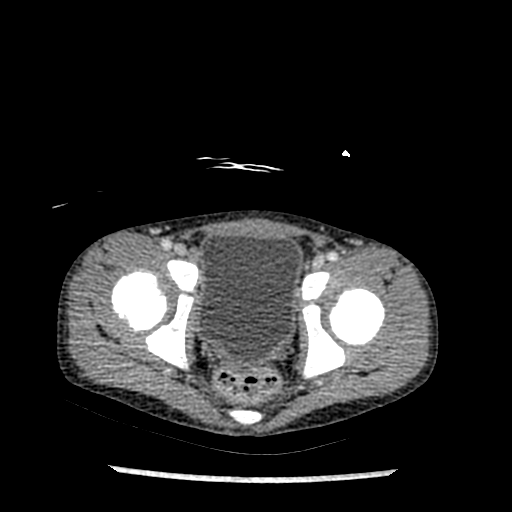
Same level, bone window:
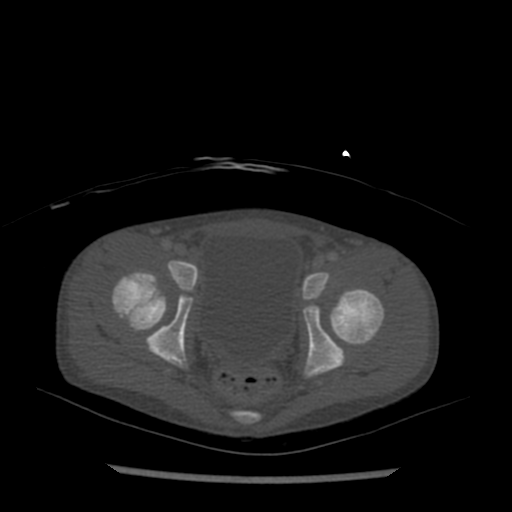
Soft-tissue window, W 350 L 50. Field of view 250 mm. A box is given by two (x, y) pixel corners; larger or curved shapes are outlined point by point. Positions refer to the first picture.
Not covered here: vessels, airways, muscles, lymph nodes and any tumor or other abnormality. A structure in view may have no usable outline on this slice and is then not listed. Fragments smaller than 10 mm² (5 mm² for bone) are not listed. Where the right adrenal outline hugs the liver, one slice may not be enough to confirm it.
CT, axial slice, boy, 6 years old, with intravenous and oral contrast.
Outlined structures:
Urinary bladder at outline (221, 232) (287, 238) (301, 250) (291, 332) (287, 340) (265, 358) (227, 358) (196, 333) (204, 283) (198, 245) (205, 235); 27.0 cm². Rectum: (210, 369)-(281, 405); 4.9 cm². Right proximal femur: (111, 273)-(166, 330); 6.0 cm². Left proximal femur: (330, 289)-(383, 343); 5.2 cm². The other bones are at outline (181, 294) (193, 298) (187, 315) (184, 332) (186, 367) (180, 367) (154, 354) (148, 349) (148, 345) (146, 343) (146, 338) (149, 335) (161, 326) (167, 325) (174, 318) (177, 310) (178, 298); (167, 260)-(198, 291); (231, 411)-(260, 423); (302, 272)-(329, 299); outline (309, 305) (315, 305) (319, 308) (320, 325) (343, 350) (344, 360) (342, 364) (336, 368) (306, 377) (304, 369) (308, 351) (308, 332) (302, 310). Skin surface: outline (246, 208) (297, 214) (367, 236) (400, 252) (417, 268) (433, 296) (439, 330) (435, 363) (419, 387) (398, 401) (332, 425) (268, 437) (227, 437) (170, 423) (91, 393) (76, 386) (63, 373) (56, 353) (58, 298) (70, 265) (85, 248) (111, 232) (138, 224).